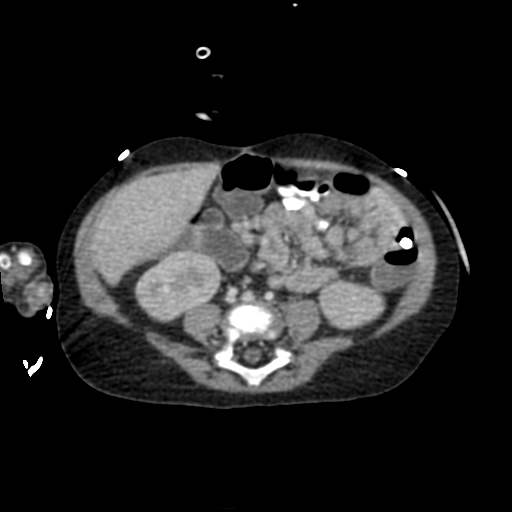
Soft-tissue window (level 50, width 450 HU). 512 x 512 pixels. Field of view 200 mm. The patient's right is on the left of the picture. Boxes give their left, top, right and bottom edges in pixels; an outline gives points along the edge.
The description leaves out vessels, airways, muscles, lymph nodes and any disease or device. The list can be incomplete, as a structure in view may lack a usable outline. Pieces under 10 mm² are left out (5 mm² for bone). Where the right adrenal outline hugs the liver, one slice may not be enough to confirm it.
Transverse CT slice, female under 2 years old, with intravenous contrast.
Structures:
- Liver: outline (214, 165) (218, 168) (211, 185) (180, 228) (110, 287) (96, 269) (89, 252) (92, 228) (108, 197) (120, 186) (139, 178)
- Gallbladder: left=202, top=207, right=223, bottom=227
- Small intestine: outline (276, 160) (326, 177) (335, 191) (347, 196) (361, 198) (370, 192) (373, 185) (379, 186) (410, 220) (416, 242) (409, 247) (387, 249) (367, 267) (345, 269) (312, 294) (269, 288) (262, 274) (248, 270) (253, 252) (230, 223) (257, 216) (269, 203) (281, 197) (273, 187)
- Large intestine: outline (202, 204) (205, 205) (201, 212) (202, 222) (213, 229) (226, 225) (246, 248) (249, 253) (249, 259) (245, 265) (237, 270) (227, 272) (211, 255) (194, 248) (172, 251) (156, 261) (147, 262) (146, 260) (151, 255) (173, 240); outline (243, 151) (273, 156) (273, 180) (271, 188) (262, 197) (263, 208) (260, 212) (243, 219) (231, 219) (213, 198) (211, 192) (219, 179) (220, 164); left=330, top=171, right=371, bottom=196; left=370, top=245, right=419, bottom=292
- Right kidney: outline (188, 250) (204, 254) (216, 264) (220, 272) (219, 285) (205, 301) (170, 321) (158, 322) (137, 302) (136, 284) (149, 268) (163, 258)
- Left kidney: outline (340, 280) (378, 290) (384, 298) (384, 307) (379, 316) (367, 324) (354, 328) (341, 329) (331, 325) (322, 313) (319, 297) (324, 285)
- Bones: left=0, top=254, right=12, bottom=269; left=20, top=253, right=30, bottom=264; outline (243, 305) (261, 308) (270, 315) (270, 321) (263, 331) (246, 332) (233, 341) (231, 344) (232, 354) (230, 359) (244, 368) (257, 370) (274, 360) (278, 356) (276, 353) (278, 349) (290, 354) (289, 360) (285, 364) (267, 373) (257, 384) (250, 383) (239, 372) (219, 365) (215, 357) (229, 342) (226, 331) (230, 326) (229, 316) (234, 309)
- Skin surface: outline (292, 133) (317, 133) (345, 140) (392, 165) (436, 205) (455, 234) (461, 255) (461, 274) (453, 317) (422, 363) (395, 387) (346, 401) (230, 409) (124, 399) (92, 387) (77, 374) (48, 317) (21, 311) (1, 296) (1, 243) (19, 242) (42, 248) (51, 246) (82, 196) (127, 152) (170, 137) (194, 137) (248, 150)